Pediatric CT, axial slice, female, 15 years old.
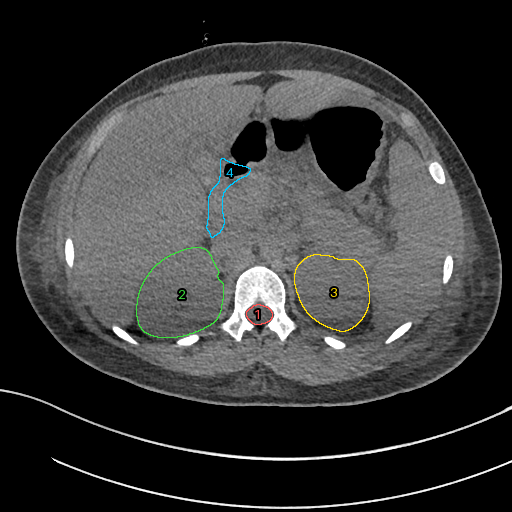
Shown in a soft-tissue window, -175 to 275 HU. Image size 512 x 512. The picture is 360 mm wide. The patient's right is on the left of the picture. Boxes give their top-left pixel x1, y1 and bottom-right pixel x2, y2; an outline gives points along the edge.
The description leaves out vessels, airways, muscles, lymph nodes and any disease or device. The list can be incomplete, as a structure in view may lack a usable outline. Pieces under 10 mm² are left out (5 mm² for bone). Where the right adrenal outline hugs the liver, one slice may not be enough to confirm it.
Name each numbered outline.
1: spinal canal
2: right kidney
3: left kidney
4: duodenum
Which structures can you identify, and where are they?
- Spinal canal: x1=246 y1=304 x2=272 y2=324
- Liver: outline [230, 85, 257, 86, 261, 89, 261, 96, 229, 137, 225, 153, 221, 155, 205, 133, 190, 135, 183, 150, 189, 171, 205, 192, 205, 241, 169, 252, 146, 271, 135, 295, 133, 317, 127, 324, 116, 325, 101, 320, 88, 305, 74, 270, 77, 196, 96, 154, 116, 125, 140, 105, 179, 91]; outline [291, 80, 315, 82, 362, 94, 374, 102, 377, 107, 375, 108, 366, 103, 333, 103, 316, 107, 295, 116, 275, 115, 265, 111, 263, 109, 263, 100, 268, 89, 277, 82]
- Gallbladder: x1=186 y1=135 x2=218 y2=186
- Spleen: outline [398, 140, 407, 141, 416, 150, 443, 197, 445, 254, 440, 295, 434, 308, 417, 322, 410, 318, 389, 332, 381, 332, 374, 324, 371, 274, 394, 247, 388, 156, 390, 146]
- Stomach: outline [340, 105, 374, 109, 385, 121, 385, 144, 379, 166, 367, 195, 357, 205, 342, 206, 334, 202, 305, 175, 257, 173, 249, 165, 237, 163, 228, 155, 231, 139, 247, 120, 258, 117, 297, 118, 320, 108]
- Pancreas: x1=223 y1=178 x2=270 y2=226; outline [293, 186, 322, 197, 331, 207, 351, 216, 374, 232, 384, 247, 377, 262, 370, 268, 366, 267, 357, 257, 341, 256, 316, 246, 308, 233, 304, 213, 294, 195]
- Duodenum: outline [221, 158, 224, 158, 235, 164, 246, 166, 250, 168, 250, 171, 246, 176, 238, 179, 231, 184, 223, 193, 222, 212, 224, 224, 220, 232, 211, 237, 206, 228, 208, 218, 208, 196, 212, 188, 219, 180]
- Small intestine: outline [288, 175, 297, 175, 308, 179, 319, 189, 321, 193, 315, 193, 300, 187, 294, 183, 289, 182, 286, 179, 286, 176]
- Right kidney: outline [191, 247, 206, 249, 218, 269, 217, 276, 223, 283, 223, 299, 217, 319, 203, 329, 183, 336, 157, 337, 144, 332, 136, 316, 137, 297, 144, 279, 162, 259]
- Left kidney: outline [313, 254, 354, 259, 365, 271, 369, 291, 368, 307, 362, 319, 348, 330, 339, 331, 319, 323, 306, 312, 299, 300, 294, 284, 295, 269, 304, 258]
- Bones: x1=65 y1=239 x2=74 y2=266; outline [112, 116, 114, 116, 116, 119, 113, 127, 103, 140, 93, 149, 94, 151, 90, 155, 88, 155, 86, 150, 90, 144, 92, 137, 97, 133, 104, 124, 104, 122]; x1=113 y1=326 x2=135 y2=343; x1=178 y1=335 x2=198 y2=345; outline [256, 266, 262, 266, 272, 271, 283, 285, 285, 293, 283, 308, 285, 314, 293, 323, 293, 328, 283, 340, 268, 326, 274, 313, 259, 295, 244, 312, 252, 327, 249, 330, 244, 330, 239, 340, 222, 326, 234, 311, 236, 284, 239, 277]; x1=325 y1=337 x2=344 y2=349; x1=386 y1=322 x2=410 y2=343; x1=402 y1=115 x2=413 y2=125; x1=429 y1=162 x2=444 y2=183; x1=443 y1=256 x2=452 y2=282
- Skin surface: outline [276, 40, 318, 44, 350, 52, 396, 76, 429, 107, 453, 139, 479, 187, 501, 258, 501, 291, 497, 310, 481, 342, 456, 367, 428, 385, 370, 403, 337, 407, 210, 405, 180, 399, 115, 379, 81, 361, 48, 330, 24, 290, 16, 257, 16, 232, 24, 197, 42, 161, 81, 116, 119, 84, 167, 58, 205, 46]